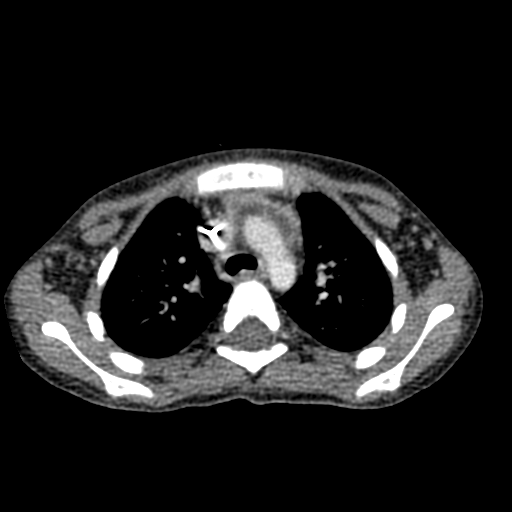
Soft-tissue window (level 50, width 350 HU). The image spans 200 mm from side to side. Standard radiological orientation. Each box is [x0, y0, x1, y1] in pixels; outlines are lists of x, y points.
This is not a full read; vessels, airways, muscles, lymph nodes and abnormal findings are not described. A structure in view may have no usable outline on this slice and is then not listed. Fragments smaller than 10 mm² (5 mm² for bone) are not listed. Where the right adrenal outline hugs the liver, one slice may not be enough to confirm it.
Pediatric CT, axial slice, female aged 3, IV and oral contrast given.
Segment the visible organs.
Right lung: outline 172,198 182,200 197,213 199,218 194,229 198,248 205,255 215,278 231,289 221,307 195,336 176,351 156,357 126,349 109,334 102,300 126,247 149,215 with a hole 196,269 203,277 202,299 188,294 180,285 190,279 with a hole 171,295 176,295 178,301 164,315 159,315 157,301; 18.5 cm². The spinal canal is at [234, 322, 266, 349]. Esophagus at [244, 268, 268, 282]. Left lung: outline 307,194 324,196 339,208 373,249 389,282 391,309 387,322 372,339 355,349 336,349 325,344 300,325 281,302 305,273 306,248 298,199 with a hole 321,258 336,260 340,275 328,282 326,289 330,295 324,304 315,306 317,291 311,281 311,271; 15.4 cm². The bones are at outline 46,322 57,322 61,324 66,329 69,338 75,347 95,366 118,378 141,384 152,394 148,396 138,393 125,393 121,395 114,395 109,393 101,376 80,358 66,343 56,337 48,336 42,331 42,325; [87, 312, 102, 340]; [97, 249, 117, 283]; [111, 352, 141, 373]; [198, 163, 282, 191]; outline 278,344 285,346 286,350 277,357 262,365 255,371 251,371 246,367 219,354 217,349 222,346 237,352 258,352 261,350 269,351; [224, 280, 279, 331]; outline 442,304 451,305 453,307 452,313 438,322 425,335 414,354 403,367 399,377 399,384 391,390 375,388 363,395 358,395 357,391 365,382 390,370 405,358 420,338 432,310; [357, 347, 383, 368]; [376, 241, 397, 274]; [392, 304, 405, 332]. The skin surface is at outline 228,148 287,148 354,162 384,176 425,213 468,261 481,288 481,315 475,334 444,375 411,397 377,409 233,401 146,413 112,409 85,401 55,387 28,365 1,306 1,293 16,271 79,206 100,190 162,164.